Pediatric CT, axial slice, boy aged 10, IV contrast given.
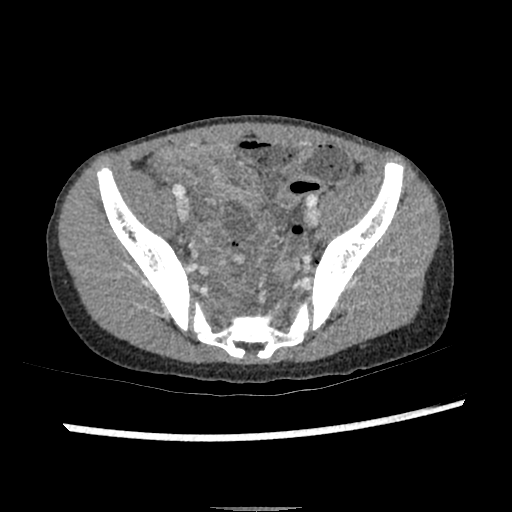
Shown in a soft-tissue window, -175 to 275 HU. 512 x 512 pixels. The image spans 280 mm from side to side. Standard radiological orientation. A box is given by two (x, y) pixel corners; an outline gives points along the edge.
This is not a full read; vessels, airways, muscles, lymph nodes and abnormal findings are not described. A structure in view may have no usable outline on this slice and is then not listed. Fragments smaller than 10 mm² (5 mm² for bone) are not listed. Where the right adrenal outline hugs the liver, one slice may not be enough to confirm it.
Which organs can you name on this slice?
Small intestine, large intestine and rectum.
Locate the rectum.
Outline (297, 221) (300, 221) (305, 227) (307, 233) (306, 247) (295, 257) (293, 261) (295, 275) (291, 281) (286, 282) (280, 278) (278, 270) (278, 258) (284, 246) (286, 233) (289, 227) (294, 222); 3.3 cm².
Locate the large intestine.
At (147, 145)-(177, 172); (272, 264)-(277, 272); (277, 178)-(327, 208); 4.8 cm².
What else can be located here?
Small intestine: outline (240, 137) (334, 144) (349, 155) (354, 172) (341, 186) (299, 175) (281, 181) (275, 191) (275, 201) (286, 210) (283, 221) (260, 241) (246, 270) (228, 279) (218, 276) (201, 262) (197, 244) (189, 234) (190, 194) (176, 180) (174, 173) (180, 161) (177, 150) (180, 144) (224, 143); 41.5 cm²
Bones: outline (102, 168) (107, 168) (112, 173) (123, 201) (136, 219) (170, 246) (184, 269) (190, 298) (185, 330) (176, 323) (159, 294) (112, 229) (99, 189) (97, 173); outline (196, 303) (200, 307) (211, 332) (215, 334) (229, 328) (235, 318) (256, 316) (268, 316) (267, 325) (269, 327) (287, 334) (300, 307) (304, 304) (307, 307) (309, 324) (300, 342) (292, 346) (281, 346) (268, 358) (260, 358) (257, 354) (265, 348) (266, 341) (233, 340) (234, 346) (244, 351) (241, 357) (234, 357) (223, 348) (204, 343) (198, 338) (193, 326); outline (389, 162) (403, 167) (402, 186) (394, 215) (384, 233) (353, 272) (328, 316) (317, 328) (312, 329) (314, 308) (311, 297) (316, 268) (328, 244) (356, 225) (373, 205) (383, 183) (385, 165)
Skin surface: outline (250, 114) (298, 118) (376, 142) (406, 157) (431, 182) (445, 206) (453, 243) (450, 310) (441, 335) (431, 346) (396, 361) (347, 375) (238, 384) (127, 369) (98, 355) (74, 332) (54, 295) (46, 251) (47, 230) (56, 200) (74, 171) (98, 152) (154, 132) (206, 118)